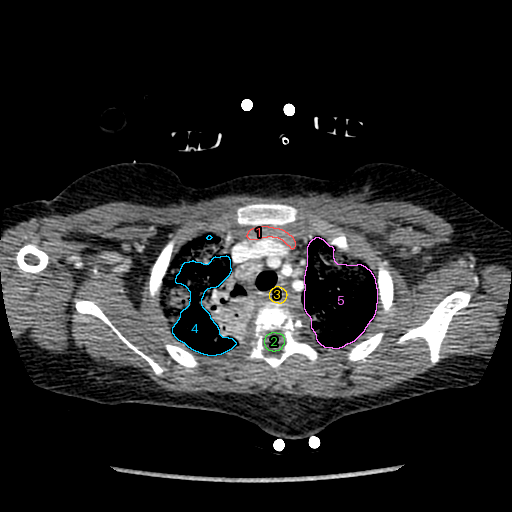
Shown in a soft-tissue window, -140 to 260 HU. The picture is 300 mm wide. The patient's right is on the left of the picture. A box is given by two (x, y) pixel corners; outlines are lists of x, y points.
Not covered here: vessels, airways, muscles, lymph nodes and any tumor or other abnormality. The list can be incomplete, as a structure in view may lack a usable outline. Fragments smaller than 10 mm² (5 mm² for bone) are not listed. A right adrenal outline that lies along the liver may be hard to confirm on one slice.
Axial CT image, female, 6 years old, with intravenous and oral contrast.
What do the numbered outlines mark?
1: thymus
2: spinal canal
3: esophagus
4: right lung
5: left lung
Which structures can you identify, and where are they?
- Right lung: outline (226, 255) (230, 259) (229, 275) (218, 286) (208, 288) (204, 292) (201, 304) (217, 325) (219, 333) (223, 337) (232, 338) (236, 344) (221, 354) (207, 355) (191, 349) (172, 333) (172, 327) (179, 318) (180, 312) (190, 300) (188, 289) (176, 283) (175, 278) (184, 262) (193, 260) (207, 264) (215, 256)
- Thymus: outline (258, 226) (268, 226) (284, 230) (293, 237) (295, 241) (294, 248) (290, 248) (281, 239) (277, 237) (268, 236) (258, 239) (249, 239) (246, 236) (248, 231)
- Spinal canal: outline (271, 332) (276, 332) (283, 335) (284, 344) (281, 349) (272, 351) (268, 350) (265, 347) (265, 336)
- Esophagus: (269, 286)-(287, 303)
- Left lung: outline (315, 237) (333, 247) (333, 257) (338, 264) (361, 264) (375, 278) (377, 303) (373, 318) (354, 341) (339, 348) (324, 347) (317, 341) (311, 328) (311, 319) (304, 309) (307, 246)
- Bones: outline (27, 245) (35, 246) (47, 256) (48, 260) (43, 269) (37, 272) (30, 272) (24, 271) (20, 268) (15, 258) (17, 256) (17, 253) (24, 246); outline (79, 301) (89, 301) (94, 303) (107, 318) (110, 325) (93, 314) (80, 313) (76, 308) (76, 304); outline (114, 330) (116, 330) (142, 354) (156, 363) (161, 368) (162, 371) (160, 373) (156, 373) (149, 362) (139, 353) (137, 353) (128, 346); outline (170, 245) (171, 254) (169, 262) (161, 277) (158, 286) (152, 293) (150, 291) (149, 286) (152, 269) (162, 252); outline (168, 345) (177, 346) (190, 354) (195, 364) (192, 367) (182, 365) (172, 357) (167, 348); outline (247, 204) (287, 204) (293, 206) (296, 209) (296, 219) (293, 222) (285, 225) (243, 225) (238, 222) (235, 214) (236, 210) (239, 207); (252, 339)-(262, 358); outline (269, 304) (277, 304) (286, 313) (286, 317) (279, 325) (276, 325) (270, 329) (263, 329) (257, 332) (256, 320) (258, 313) (260, 310); outline (297, 320) (299, 321) (300, 325) (293, 330) (291, 336) (296, 342) (308, 345) (316, 353) (317, 355) (315, 359) (312, 360) (303, 353) (293, 353) (276, 366) (270, 365) (266, 360) (268, 358) (279, 359) (284, 353) (286, 345) (285, 326) (290, 321); (332, 236)-(345, 247); outline (377, 334) (381, 334) (380, 340) (377, 345) (363, 359) (354, 361) (352, 360) (351, 354) (355, 347); outline (381, 270) (385, 271) (389, 275) (392, 283) (393, 296) (391, 305) (388, 310) (384, 307) (378, 284) (378, 275); outline (455, 292) (464, 292) (469, 294) (469, 300) (467, 305) (459, 309) (459, 312) (452, 316) (440, 344) (438, 358) (436, 361) (432, 361) (428, 342) (424, 337) (418, 336) (403, 341) (400, 339) (410, 330) (422, 326) (429, 319) (436, 307) (446, 297)
- Skin surface: outline (125, 162) (163, 166) (194, 186) (272, 173) (333, 179) (372, 163) (405, 166) (436, 180) (510, 232) (510, 299) (485, 368) (476, 381) (465, 387) (434, 391) (354, 413) (328, 425) (309, 440) (301, 438) (285, 444) (281, 439) (272, 439) (255, 425) (225, 413) (143, 403) (96, 403) (43, 388) (32, 378) (22, 359) (1, 300) (1, 216) (17, 204) (57, 194) (88, 172)